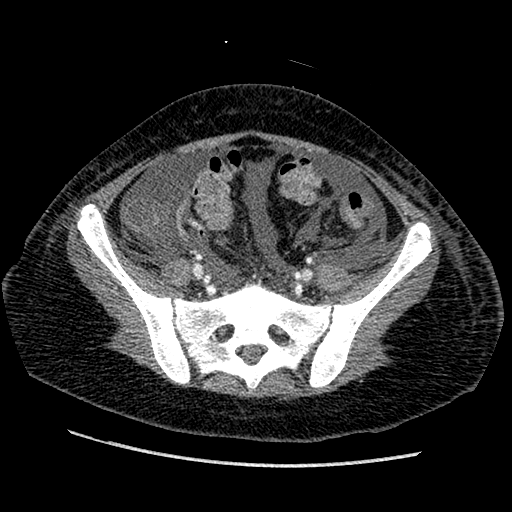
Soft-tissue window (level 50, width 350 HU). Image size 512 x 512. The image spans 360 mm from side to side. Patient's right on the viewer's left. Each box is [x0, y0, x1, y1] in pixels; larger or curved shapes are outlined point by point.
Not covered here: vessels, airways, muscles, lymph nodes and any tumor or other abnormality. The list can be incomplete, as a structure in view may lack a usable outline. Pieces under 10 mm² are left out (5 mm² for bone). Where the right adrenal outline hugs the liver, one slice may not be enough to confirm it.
Pediatric CT, axial slice, 12 y, girl, with intravenous contrast.
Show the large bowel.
Outline 144,197 148,197 156,203 159,208 159,221 157,227 153,230 147,233 137,233 125,226 123,220 124,213 127,207 132,202; outline 225,153 236,155 238,172 230,181 233,204 231,222 222,233 216,235 193,208 192,184 200,170 212,158 219,157; outline 298,157 307,160 321,177 321,192 317,201 313,204 295,203 282,199 282,191 276,179 280,168 283,164; outline 350,190 357,190 361,192 368,198 371,204 367,217 358,227 347,224 340,217 338,210 338,205 341,197; area 31.3 cm².
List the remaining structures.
Bone: outline 90,204 100,214 113,253 128,276 146,293 158,298 170,298 175,336 189,372 186,382 172,379 162,369 155,358 145,320 133,298 96,255 78,228 81,211; outline 419,222 425,224 430,232 430,251 366,314 355,332 343,367 325,385 315,387 310,379 314,356 330,330 328,326 314,342 312,350 303,353 294,367 281,365 271,369 255,386 252,382 249,387 239,375 223,370 202,372 198,361 190,355 182,330 175,323 177,298 187,302 208,302 256,286 301,305 330,306 329,327 334,306 363,298 388,274 411,228 with a hole 270,325 287,332 292,344 288,350 282,350 270,341 265,332 with a hole 227,326 234,329 235,335 221,347 212,340 220,329 with a hole 251,339 264,346 266,357 248,367 240,363 235,348
Body surface (skin): outline 230,84 289,86 333,102 393,146 448,202 491,262 503,303 497,339 478,381 469,391 436,411 387,431 317,443 270,443 189,435 145,425 66,395 30,373 10,326 1,296 1,279 20,255 38,219 81,168 147,117 193,92